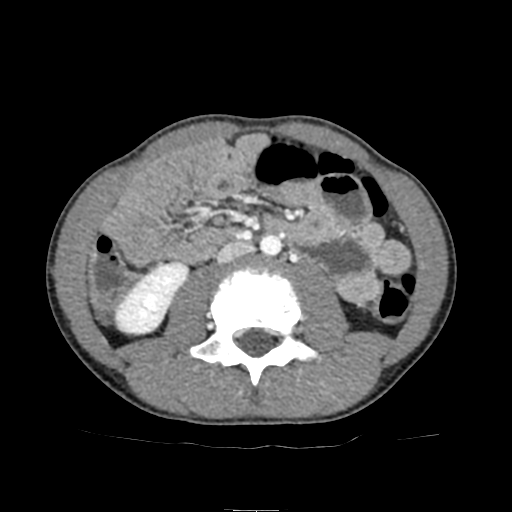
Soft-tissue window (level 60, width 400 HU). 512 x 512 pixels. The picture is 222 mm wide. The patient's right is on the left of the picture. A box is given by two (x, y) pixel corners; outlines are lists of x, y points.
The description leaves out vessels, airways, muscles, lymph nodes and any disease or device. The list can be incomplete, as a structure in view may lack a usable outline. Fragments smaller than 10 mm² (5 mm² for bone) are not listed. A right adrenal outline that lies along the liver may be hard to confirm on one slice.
Transverse CT slice, 5-year-old male, IV contrast given.
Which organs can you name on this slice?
Large intestine, liver, small intestine and right kidney.
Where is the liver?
At (90, 249)-(95, 262).
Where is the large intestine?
Outline (100, 234) (105, 234) (112, 239) (125, 266) (129, 270) (142, 274) (122, 295) (113, 309) (111, 316) (113, 324) (111, 326) (104, 326) (96, 320) (88, 291) (88, 268) (97, 258) (96, 242); (270, 133)-(315, 152); (317, 150)-(355, 175); outline (364, 176) (369, 176) (374, 179) (387, 198) (388, 209) (383, 215) (379, 217) (375, 217) (373, 215) (370, 200) (360, 181); (375, 272)-(416, 323).
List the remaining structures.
- Small intestine: outline (254, 133) (266, 134) (271, 145) (289, 144) (312, 154) (319, 177) (354, 176) (367, 199) (370, 216) (381, 225) (388, 238) (407, 247) (412, 261) (405, 270) (398, 274) (375, 270) (378, 290) (373, 310) (344, 299) (323, 267) (288, 247) (284, 231) (276, 234) (262, 231) (263, 211) (287, 222) (296, 222) (308, 213) (306, 205) (282, 205) (250, 188) (227, 198) (202, 195) (180, 210) (167, 207) (162, 210) (158, 226) (175, 232) (185, 242) (194, 239) (208, 220) (219, 215) (240, 226) (229, 243) (210, 245) (203, 258) (193, 264) (168, 258) (136, 268) (126, 259) (114, 238) (98, 229) (129, 182) (151, 161) (201, 141) (223, 139) (233, 145) (238, 137)
- Right kidney: outline (172, 261) (185, 264) (189, 269) (189, 274) (172, 296) (159, 326) (154, 331) (142, 335) (120, 331) (114, 322) (114, 313) (120, 302) (145, 275)
- Bones: outline (241, 270) (277, 275) (289, 283) (301, 314) (291, 328) (290, 336) (314, 352) (311, 357) (293, 358) (283, 365) (266, 366) (255, 383) (243, 364) (209, 362) (191, 353) (194, 346) (215, 331) (211, 306) (220, 285) with a hole (246, 327) (278, 331) (284, 340) (261, 357) (249, 356) (232, 340) (236, 331)
- Skin surface: outline (206, 114) (249, 117) (300, 115) (332, 122) (413, 175) (439, 207) (451, 235) (456, 264) (455, 290) (448, 315) (431, 345) (413, 366) (379, 398) (359, 411) (332, 421) (295, 425) (204, 425) (168, 419) (133, 405) (104, 384) (80, 360) (58, 327) (48, 298) (46, 264) (52, 233) (71, 196) (94, 172) (155, 132) (177, 121)